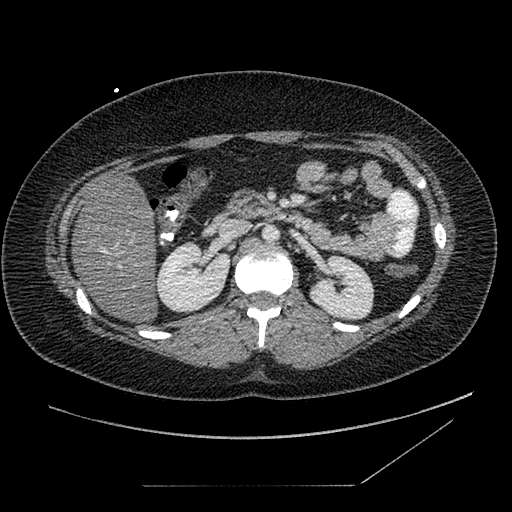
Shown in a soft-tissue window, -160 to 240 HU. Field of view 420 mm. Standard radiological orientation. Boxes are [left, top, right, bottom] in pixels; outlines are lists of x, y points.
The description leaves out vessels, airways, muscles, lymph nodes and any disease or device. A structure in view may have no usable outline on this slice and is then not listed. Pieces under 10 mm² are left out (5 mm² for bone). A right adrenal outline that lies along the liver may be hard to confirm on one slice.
Axial CT, male aged 16, IV and oral contrast given.
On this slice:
Spinal canal: [252, 291, 271, 308]
Liver: outline 115,173 125,173 134,178 152,215 157,314 149,323 124,321 104,310 90,296 72,263 72,232 80,208 89,191
Duodenum: outline 245,191 252,191 264,197 277,208 298,214 302,219 301,222 291,223 280,219 259,217 231,217 227,219 213,235 206,235 206,230 210,223 231,201
Small intestine: outline 365,158 378,164 392,188 407,190 417,201 413,245 403,256 377,260 324,250 310,240 302,227 303,222 311,221 340,232 358,232 372,218 384,213 386,202 370,193 357,177 328,181 314,190 301,189 294,182 296,170 304,163 339,163
Large intestine: outline 182,158 206,166 211,173 211,179 192,205 179,238 173,244 164,247 156,239 155,217 150,199 158,187 163,167 173,160; [384, 262, 420, 279]
Right kidney: outline 187,242 198,246 206,259 218,252 226,253 229,264 220,291 209,303 196,310 179,312 169,308 160,299 157,277 170,254
Left kidney: outline 332,255 351,260 359,265 368,276 373,287 373,304 371,311 366,316 359,319 338,317 324,310 311,298 309,290 323,275 327,267 327,260
Bones: outline 79,290 83,293 89,304 88,312 85,311 78,302 77,292; [142, 332, 167, 339]; [236, 255, 292, 294]; outline 250,308 256,308 261,311 271,308 279,309 279,312 275,316 271,317 265,324 265,332 262,345 258,343 258,333 260,328 259,323 255,318 251,317 248,314 248,310; [335, 323, 356, 331]; outline 415,296 419,298 417,303 408,312 401,315 401,312 405,305; [419, 181, 424, 187]; [435, 225, 445, 246]
Skin surface: outline 233,70 287,72 374,90 419,114 467,159 491,204 497,253 491,284 477,320 466,337 443,359 392,383 336,397 307,401 242,397 213,403 186,403 133,395 95,383 48,363 22,338 10,316 1,288 1,235 14,199 39,158 78,120 117,96 181,76